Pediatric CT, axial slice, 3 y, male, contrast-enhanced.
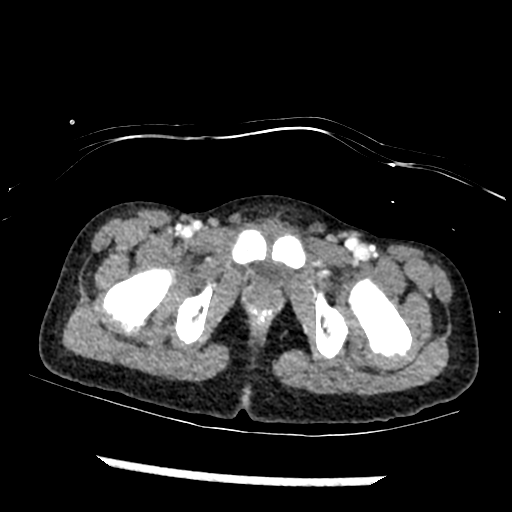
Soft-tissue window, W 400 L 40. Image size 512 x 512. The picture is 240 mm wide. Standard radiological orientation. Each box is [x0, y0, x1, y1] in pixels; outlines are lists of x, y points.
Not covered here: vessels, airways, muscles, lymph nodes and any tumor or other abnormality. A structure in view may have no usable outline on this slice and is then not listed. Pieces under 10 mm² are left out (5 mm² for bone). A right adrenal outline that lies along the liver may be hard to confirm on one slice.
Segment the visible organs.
The right proximal femur is at outline 164,267 174,269 174,281 159,303 145,317 144,324 139,330 126,330 104,311 104,297 113,286 139,273. The prostate is at [242, 280, 285, 309]. The urinary bladder is at [247, 260, 288, 285]. Rectum: [247, 308, 275, 326]. Left proximal femur: outline 366,279 371,279 377,285 409,330 409,348 403,354 387,357 376,353 370,346 368,337 349,301 355,285. Other bones: [175, 285, 212, 343]; [232, 230, 266, 263]; [271, 235, 305, 268]; [315, 293, 347, 358]. The outer skin contour is at outline 258,195 300,200 373,234 418,242 444,255 461,275 473,310 478,363 470,384 455,398 400,419 361,425 276,425 245,417 220,419 173,411 79,385 49,370 40,354 42,320 66,256 90,220 108,208 127,202 154,202 200,211.